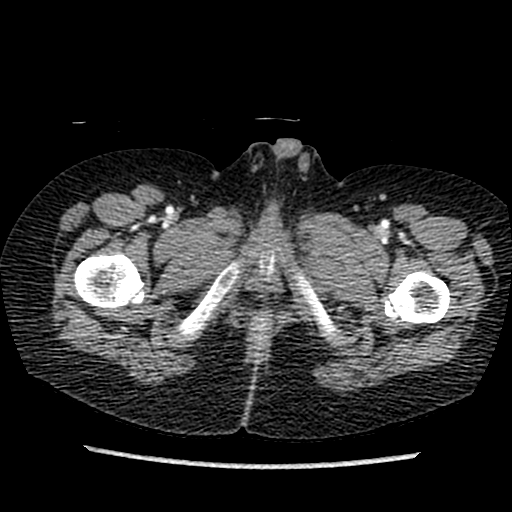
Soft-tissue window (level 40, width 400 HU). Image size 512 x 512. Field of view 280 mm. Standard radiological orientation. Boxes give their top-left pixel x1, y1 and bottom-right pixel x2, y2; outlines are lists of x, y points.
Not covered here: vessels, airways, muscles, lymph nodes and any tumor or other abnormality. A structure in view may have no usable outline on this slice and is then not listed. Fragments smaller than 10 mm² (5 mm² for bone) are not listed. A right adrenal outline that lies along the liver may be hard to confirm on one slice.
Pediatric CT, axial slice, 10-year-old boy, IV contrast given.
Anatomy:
Right proximal femur at outline [104, 255, 122, 255, 133, 265, 143, 288, 143, 297, 139, 302, 115, 307, 99, 306, 88, 303, 80, 296, 74, 279, 78, 266, 85, 258]. The left proximal femur is at outline [413, 273, 426, 274, 446, 285, 449, 299, 446, 310, 439, 320, 413, 323, 387, 315, 385, 311, 387, 296, 406, 277]. Other bones at outline [231, 265, 233, 265, 238, 272, 237, 281, 227, 289, 219, 301, 214, 303, 215, 305, 209, 311, 207, 317, 205, 319, 203, 318, 200, 322, 202, 325, 195, 329, 192, 334, 183, 333, 183, 330, 181, 329, 181, 324, 200, 304, 221, 273]; outline [300, 276, 302, 276, 310, 283, 309, 284, 315, 294, 315, 297, 317, 298, 317, 301, 321, 304, 328, 319, 331, 322, 330, 324, 333, 327, 331, 331, 326, 331, 327, 328, 320, 323, 320, 321, 314, 314, 313, 311, 315, 308, 311, 303, 308, 302, 308, 298, 306, 296, 307, 295, 302, 293, 298, 289, 298, 283, 301, 279]. Outer skin contour: outline [284, 138, 298, 140, 311, 147, 325, 166, 337, 175, 384, 164, 430, 168, 456, 174, 481, 185, 505, 206, 510, 214, 510, 299, 489, 359, 477, 383, 463, 400, 410, 422, 345, 439, 293, 443, 272, 441, 247, 433, 201, 439, 154, 433, 116, 421, 64, 397, 28, 370, 1, 299, 1, 243, 24, 208, 49, 181, 78, 162, 117, 150, 174, 148, 223, 165, 255, 144].